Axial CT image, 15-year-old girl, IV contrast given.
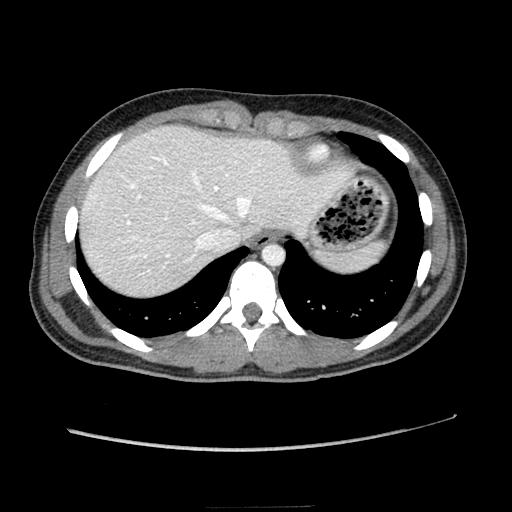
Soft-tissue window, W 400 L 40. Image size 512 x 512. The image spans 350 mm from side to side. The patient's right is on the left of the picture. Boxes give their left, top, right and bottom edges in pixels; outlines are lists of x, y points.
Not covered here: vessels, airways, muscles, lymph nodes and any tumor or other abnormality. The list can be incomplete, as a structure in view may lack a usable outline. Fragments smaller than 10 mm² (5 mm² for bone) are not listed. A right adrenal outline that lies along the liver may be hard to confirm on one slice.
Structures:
Right lung at outline (239, 248) (245, 248) (247, 252) (229, 272) (225, 288) (214, 307) (202, 319) (184, 329) (157, 335) (138, 335) (119, 327) (92, 298) (78, 270) (78, 261) (81, 259) (89, 273) (110, 292) (132, 300) (151, 300) (179, 290) (209, 264). Liver: outline (165, 126) (179, 126) (219, 137) (277, 142) (284, 148) (293, 167) (304, 177) (325, 174) (346, 165) (355, 173) (317, 212) (303, 237) (284, 228) (262, 228) (209, 261) (181, 285) (157, 295) (133, 297) (110, 288) (92, 271) (80, 242) (80, 217) (88, 189) (105, 162) (132, 139). Spinal canal: outline (249, 303) (254, 303) (259, 307) (259, 315) (257, 318) (250, 319) (244, 315) (244, 307). Esophagus at outline (267, 231) (278, 231) (280, 233) (280, 236) (270, 240) (260, 247) (254, 247) (254, 239) (259, 234). Left lung: outline (343, 132) (380, 144) (405, 167) (421, 217) (421, 252) (403, 302) (382, 325) (352, 337) (325, 335) (316, 332) (314, 327) (301, 325) (288, 310) (278, 283) (288, 256) (286, 243) (290, 240) (299, 244) (317, 269) (334, 276) (363, 274) (381, 264) (390, 253) (400, 219) (398, 197) (388, 178) (375, 165) (363, 161) (341, 139) with a hole (353, 311) (360, 316) (351, 318) (349, 315). The heart is at outline (308, 137) (320, 137) (337, 144) (343, 151) (343, 163) (338, 167) (314, 175) (301, 173) (293, 164) (288, 153) (288, 147) (291, 143). Stomach: outline (361, 175) (377, 182) (387, 196) (388, 207) (380, 231) (368, 243) (354, 249) (333, 250) (315, 244) (310, 239) (309, 231) (316, 216) (346, 184). The spleen is at outline (376, 240) (383, 240) (385, 242) (385, 247) (379, 258) (367, 267) (353, 272) (338, 272) (331, 270) (323, 266) (312, 253) (314, 250) (332, 253) (348, 252) (362, 248). The bones are at outline (72, 207) (74, 207) (77, 211) (78, 221) (73, 238) (68, 241) (65, 236) (65, 218) (69, 209); outline (71, 267) (77, 271) (81, 279) (86, 291) (88, 304) (84, 302) (72, 285) (69, 276) (69, 270); outline (118, 134) (121, 135) (111, 153) (94, 172) (87, 176) (86, 171) (91, 159) (109, 139); outline (115, 328) (123, 330) (139, 338) (147, 347) (151, 349) (147, 352) (144, 352) (136, 350) (126, 345) (112, 333) (111, 331); outline (250, 261) (257, 262) (268, 269) (274, 282) (275, 298) (281, 299) (291, 318) (304, 333) (296, 334) (290, 331) (273, 310) (278, 320) (262, 330) (250, 351) (241, 332) (231, 322) (221, 321) (232, 308) (230, 305) (205, 332) (197, 336) (189, 336) (187, 332) (190, 329) (207, 317) (224, 297) (230, 296) (230, 287) (235, 272) (240, 266) with a hole (251, 301) (257, 303) (262, 309) (258, 320) (265, 325) (262, 328) (248, 329) (241, 326) (245, 321) (242, 308); outline (390, 322) (395, 322) (396, 325) (392, 331) (381, 341) (365, 349) (359, 350) (355, 348) (368, 335); outline (380, 135) (387, 136) (399, 143) (407, 152) (409, 159) (407, 161) (403, 161) (397, 157) (382, 142) (379, 137); outline (426, 251) (429, 251) (431, 255) (430, 266) (423, 281) (420, 285) (418, 285) (417, 272) (421, 264) (422, 255); outline (422, 193) (424, 193) (428, 197) (431, 204) (432, 221) (430, 224) (427, 224) (422, 218) (419, 205) (419, 196). The skin surface is at outline (174, 88) (346, 96) (379, 106) (412, 129) (435, 155) (451, 184) (463, 218) (467, 244) (465, 273) (459, 295) (435, 334) (394, 361) (343, 375) (291, 383) (179, 381) (88, 363) (60, 348) (38, 323) (29, 295) (32, 236) (40, 204) (68, 153) (96, 121) (134, 98).